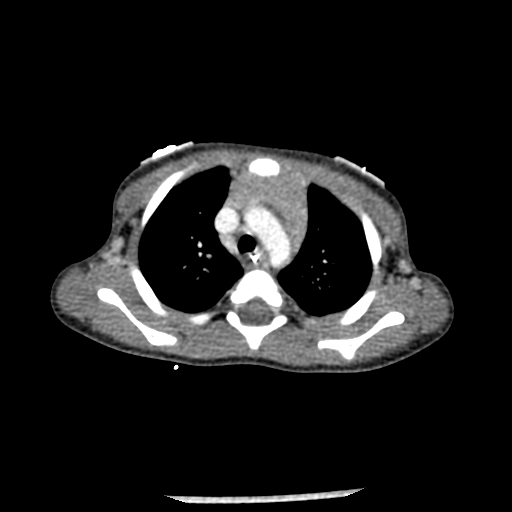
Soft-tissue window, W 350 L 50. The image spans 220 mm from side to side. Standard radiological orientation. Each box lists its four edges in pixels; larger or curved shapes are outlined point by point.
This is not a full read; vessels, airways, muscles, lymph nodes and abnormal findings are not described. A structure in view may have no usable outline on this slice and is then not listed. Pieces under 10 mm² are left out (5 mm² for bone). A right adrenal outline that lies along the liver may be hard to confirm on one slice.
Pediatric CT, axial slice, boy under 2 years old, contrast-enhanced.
Anatomy:
| Label | Position |
|---|---|
| Right lung | outline (216, 168) (226, 171) (228, 184) (212, 225) (220, 245) (240, 271) (211, 304) (187, 310) (158, 296) (142, 268) (141, 242) (150, 220) (173, 190) with a hole (198, 241) (211, 254) (209, 259) (197, 256) |
| Thymus | outline (245, 173) (286, 179) (301, 186) (306, 196) (306, 228) (297, 250) (292, 245) (283, 216) (274, 206) (261, 202) (244, 207) (225, 204) (232, 180) |
| Spinal canal | outline (251, 298) (262, 299) (267, 302) (270, 307) (270, 317) (268, 321) (263, 325) (250, 325) (246, 323) (241, 317) (240, 311) (244, 302) |
| Esophagus | left=243, top=251, right=267, bottom=269 |
| Left lung | outline (313, 187) (327, 192) (357, 220) (370, 261) (369, 279) (359, 297) (346, 307) (324, 314) (305, 310) (280, 282) (280, 274) (294, 261) (306, 238) (309, 192) |
| Bones | outline (101, 288) (107, 288) (112, 290) (118, 296) (130, 313) (139, 322) (149, 328) (174, 337) (176, 339) (175, 342) (173, 344) (160, 345) (151, 343) (141, 330) (116, 305) (100, 299) (97, 292); outline (135, 269) (141, 274) (153, 292) (160, 307) (164, 311) (163, 314) (159, 314) (151, 309) (140, 295) (132, 275) (132, 271); outline (177, 172) (182, 172) (182, 174) (168, 190) (146, 221) (143, 223) (142, 222) (144, 212) (152, 196) (166, 179); outline (229, 312) (233, 312) (238, 317) (239, 322) (244, 326) (267, 326) (277, 316) (283, 316) (286, 319) (284, 323) (268, 332) (261, 339) (256, 348) (252, 348) (245, 336) (227, 319) (227, 315); outline (253, 271) (258, 271) (266, 274) (275, 284) (276, 290) (281, 297) (281, 303) (278, 306) (273, 306) (269, 304) (258, 295) (255, 295) (246, 301) (238, 304) (232, 301) (232, 293) (236, 290) (241, 280) (244, 276); left=249, top=159, right=279, bottom=175; outline (391, 311) (399, 312) (404, 317) (403, 321) (399, 324) (383, 327) (371, 335) (357, 347) (353, 356) (349, 359) (344, 357) (337, 349) (328, 347) (320, 348) (318, 346) (318, 343) (323, 340) (356, 338) (371, 329) (380, 319); left=341, top=291, right=375, bottom=324; left=362, top=215, right=381, bottom=263 |
| Skin surface | outline (186, 142) (239, 142) (319, 152) (352, 161) (374, 174) (391, 191) (403, 211) (413, 257) (449, 294) (453, 310) (443, 334) (424, 349) (377, 369) (353, 373) (298, 373) (256, 365) (186, 365) (142, 357) (103, 345) (69, 327) (57, 315) (52, 303) (52, 290) (57, 278) (102, 242) (110, 226) (116, 193) (136, 166) (163, 148) |